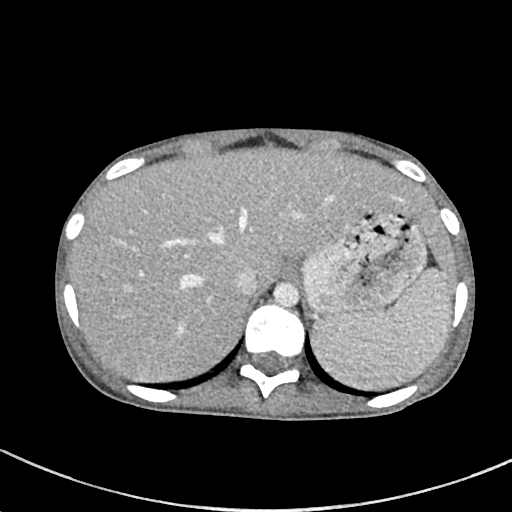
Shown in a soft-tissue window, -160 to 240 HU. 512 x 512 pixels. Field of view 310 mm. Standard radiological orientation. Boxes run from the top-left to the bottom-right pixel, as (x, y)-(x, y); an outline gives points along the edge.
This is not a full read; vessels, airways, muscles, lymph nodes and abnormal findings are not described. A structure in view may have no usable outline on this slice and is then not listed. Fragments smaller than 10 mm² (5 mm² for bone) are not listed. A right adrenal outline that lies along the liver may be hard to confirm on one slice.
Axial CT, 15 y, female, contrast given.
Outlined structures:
Spinal canal: (257, 353)-(282, 373). Left lung at outline (307, 348) (311, 351) (319, 367) (332, 380) (350, 389) (351, 391) (340, 390) (324, 382) (314, 372) (306, 354). Esophagus at (278, 263)-(299, 281). Liver: outline (242, 149) (346, 153) (421, 185) (435, 203) (453, 250) (454, 291) (448, 285) (424, 229) (412, 214) (383, 205) (361, 207) (338, 227) (311, 242) (297, 259) (278, 266) (275, 278) (250, 301) (241, 334) (215, 364) (178, 380) (136, 381) (122, 377) (83, 337) (76, 290) (66, 266) (68, 246) (84, 227) (88, 204) (103, 184) (166, 160) (213, 156). Spleen: outline (430, 268) (441, 272) (452, 312) (448, 335) (432, 362) (408, 381) (383, 389) (352, 387) (332, 376) (312, 348) (310, 333) (313, 325) (324, 318) (388, 311). Stomach at outline (367, 207) (401, 210) (417, 221) (425, 238) (425, 268) (388, 308) (318, 315) (308, 306) (302, 293) (301, 258) (317, 240) (335, 232) (355, 213). The skeleton is at (64, 285)-(78, 325); (66, 214)-(84, 238); outline (127, 159) (142, 159) (143, 161) (140, 165) (127, 173) (111, 179) (108, 179) (106, 177) (108, 171) (115, 164); outline (131, 385) (163, 390) (173, 394) (175, 397) (163, 402) (150, 401) (132, 393) (128, 389) (128, 386); outline (247, 364) (251, 365) (256, 370) (260, 371) (267, 377) (272, 377) (279, 373) (289, 370) (296, 370) (298, 372) (298, 377) (295, 381) (278, 384) (265, 397) (258, 384) (253, 379) (242, 375) (240, 372) (241, 368); (246, 305)-(303, 356); outline (410, 386) (415, 386) (416, 389) (409, 396) (397, 403) (384, 407) (373, 407) (368, 405) (368, 402) (378, 396) (388, 394); outline (404, 160) (409, 161) (417, 166) (422, 171) (425, 178) (422, 181) (418, 181) (403, 173) (397, 167) (397, 163); (440, 209)-(459, 234); (453, 283)-(467, 325). Outer skin contour: outline (263, 125) (341, 129) (395, 146) (416, 159) (454, 205) (463, 222) (471, 252) (475, 305) (465, 355) (452, 377) (435, 393) (393, 413) (350, 419) (285, 421) (172, 413) (137, 407) (104, 394) (84, 377) (73, 362) (58, 324) (54, 278) (62, 228) (88, 186) (115, 159) (140, 146) (198, 130).